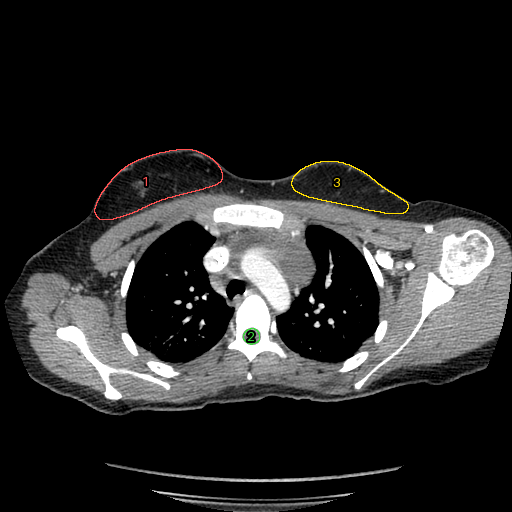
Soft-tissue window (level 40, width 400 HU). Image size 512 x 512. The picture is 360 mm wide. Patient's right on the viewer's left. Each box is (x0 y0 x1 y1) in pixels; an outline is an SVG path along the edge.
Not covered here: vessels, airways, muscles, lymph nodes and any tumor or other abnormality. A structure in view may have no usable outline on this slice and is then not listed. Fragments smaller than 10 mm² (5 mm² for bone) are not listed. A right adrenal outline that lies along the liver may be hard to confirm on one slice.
Transverse CT slice, 16 y, girl, IV and oral contrast given.
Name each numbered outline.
1: right breast
2: spinal canal
3: left breast
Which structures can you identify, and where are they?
Right breast: outline M176 149H192L212 158L221 169V181L203 189L162 199L113 219H99L96 216L94 208L101 192L121 169L146 156Z
Right lung: outline M184 222L197 224L213 238L201 257V264L210 288L223 299L231 315L222 335L208 349L175 361L165 352L159 354L151 344L146 347L133 338L128 328L127 303L134 272L146 251L161 236Z with a hole M205 291L209 292L206 301H193L195 295Z with a hole M175 299H181L182 303L176 306L172 303Z with a hole M187 301L195 305L191 310L185 307Z with a hole M186 312L193 315L183 326L181 319Z with a hole M202 317L207 325L198 330L197 322Z
Esophagus: (237 286 255 302)
Spinal canal: (243 328 259 344)
Left lung: outline M310 225L324 226L348 239L362 254L379 292L375 331L351 356L337 363L309 359L292 351L281 340L276 326V317L290 306L314 273V262L305 241V230Z
Left breast: outline M320 161L343 162L363 171L406 201L407 210L403 213H384L308 197L295 191L291 185L293 176L305 166Z
Bones: outline M67 326H75L82 331L90 351L103 364L121 371L127 370L139 374L150 375L169 384V388L166 389L159 384L131 375L129 373L124 374L111 372L108 375V381L110 385L121 394V397L117 399L106 397L104 393L106 390L105 384L96 368L85 358L80 349L74 343L57 338L56 331L61 327Z; outline M131 262H133L134 267L127 290L123 296L120 291L121 284L128 265Z; outline M123 333H126L131 338L137 350V355H133L130 353L125 346L122 339Z; (148 361 177 377); (213 204 284 228); outline M251 292L257 294L265 302L270 315V322L275 323V331L272 332L269 330L268 336L271 342H275L279 346L285 355L284 357L276 352L264 351L260 352L250 360L239 350L230 349L228 347L236 338L237 309L242 305Z with a hole M252 327L257 329L261 336L259 341L252 345L246 343L242 339L243 332Z; outline M362 351L366 352L367 356L359 365L345 372L340 370L348 359Z; outline M468 230H479L489 238L494 250L489 264L469 283L460 285L449 283L448 285L454 290L451 299L434 308L426 316L413 337L396 354L373 371L357 388L355 384L397 350L418 323L428 273L432 272L447 283L439 272L443 239L451 234L460 237Z; outline M364 248L371 254L375 260L376 259V265L383 279V285L381 286L374 278L370 266L364 255Z; (375 320 387 342)
Skin surface: outline M177 149L197 150L234 174L255 180L281 178L320 161L342 162L363 171L406 199L445 202L479 212L498 222L510 232V296L486 363L479 370L447 383H413L341 401L264 397L212 403L181 411H135L119 415L98 411L40 384L24 363L6 309L8 294L22 269L34 254L87 215L104 186L119 170L144 156Z